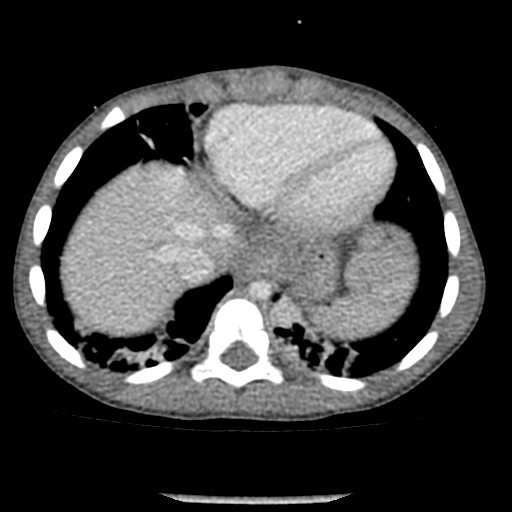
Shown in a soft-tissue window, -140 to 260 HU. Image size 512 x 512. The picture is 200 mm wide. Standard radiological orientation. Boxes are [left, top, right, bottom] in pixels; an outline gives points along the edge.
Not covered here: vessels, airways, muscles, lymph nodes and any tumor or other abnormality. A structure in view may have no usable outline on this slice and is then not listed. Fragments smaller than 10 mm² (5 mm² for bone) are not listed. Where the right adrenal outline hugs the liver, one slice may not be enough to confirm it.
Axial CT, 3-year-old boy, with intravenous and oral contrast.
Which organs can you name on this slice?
Spinal canal, right lung, left lung, heart, esophagus, liver, spleen, stomach and small intestine.
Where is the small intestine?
Outline 372,222 391,223 404,229 413,240 416,258 383,279 357,291 351,291 344,285 346,258 358,232 364,225; 5.4 cm².
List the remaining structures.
Spinal canal: [223, 343, 254, 368]
Right lung: outline 168,105 181,106 187,117 189,149 176,160 143,156 117,171 90,193 65,234 56,257 60,297 76,337 69,341 57,328 55,317 48,308 42,267 44,241 60,192 84,153 103,134 144,110 with a hole 136,118 140,121 140,129 153,139 155,150 150,150 136,133; [96, 337, 120, 359]; [127, 337, 152, 348]; outline 224,277 230,280 230,287 213,305 207,322 197,338 193,341 189,341 181,336 173,336 170,333 169,328 170,325 177,320 176,309 178,303 184,296 190,291 209,286; 16.0 cm²
Left lung: outline 379,122 395,129 415,149 433,187 443,222 446,273 437,308 411,348 388,365 357,374 353,367 362,354 357,347 389,333 422,298 419,294 423,279 423,252 417,234 403,222 379,213 400,167 396,148; 11.8 cm²
Heart: outline 234,98 326,101 369,117 395,154 395,172 386,193 367,214 333,236 287,238 255,222 208,180 196,159 195,138 200,117 216,102; 33.7 cm²
Esophagus: [232, 239, 291, 282]; 3.1 cm²
Liver: outline 145,162 162,162 190,169 232,214 246,224 247,232 229,266 210,281 182,290 150,332 122,336 96,331 81,322 64,292 61,263 66,242 77,217 91,198 117,175; 33.5 cm²
Spleen: outline 415,262 419,262 418,278 407,305 390,325 371,336 354,340 327,337 314,328 300,306 300,302 324,304 363,291; 7.1 cm²
Stomach: outline 322,239 333,241 339,249 339,282 335,293 330,298 324,301 312,302 297,297 292,290 293,265 291,248 296,244; 4.2 cm²
Bones: [29, 266, 44, 304]; [33, 205, 51, 244]; [47, 330, 83, 367]; [54, 147, 81, 185]; [102, 107, 124, 127]; [127, 362, 171, 383]; outline 234,299 249,300 261,315 262,329 268,336 267,360 279,371 280,382 256,378 236,386 219,377 206,377 200,381 194,379 193,369 208,357 210,335 214,330 216,314 221,306 with a hole 236,339 242,339 259,356 255,364 240,372 223,364 218,357; [320, 375, 363, 391]; [399, 332, 437, 369]; [418, 144, 445, 193]; [441, 276, 458, 316]; [444, 212, 460, 255]
Skin surface: outline 254,65 295,66 366,84 395,101 425,132 447,165 481,256 485,288 477,321 455,352 415,387 384,405 358,413 289,424 179,421 130,413 100,403 70,385 43,361 18,319 13,294 14,261 24,218 36,188 63,142 96,109 112,98 130,90 193,74